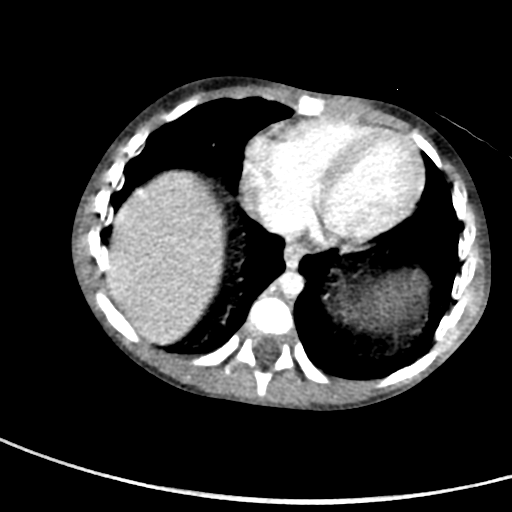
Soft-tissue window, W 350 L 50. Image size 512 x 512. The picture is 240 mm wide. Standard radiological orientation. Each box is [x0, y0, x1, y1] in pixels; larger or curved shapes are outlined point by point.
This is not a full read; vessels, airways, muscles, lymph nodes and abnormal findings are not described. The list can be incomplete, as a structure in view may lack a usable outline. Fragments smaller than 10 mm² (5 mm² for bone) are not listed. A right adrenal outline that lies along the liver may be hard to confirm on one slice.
CT, axial slice, female, 4 years old, contrast given.
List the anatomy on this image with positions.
Spinal canal: [254, 338, 280, 363]. Right lung: outline 249,99 260,100 267,106 282,107 288,115 271,121 246,139 241,146 234,178 199,163 169,163 150,171 117,202 126,183 127,167 141,154 153,134 203,104 215,100; outline 255,226 282,243 279,257 283,263 283,268 262,289 253,296 250,295 248,297 249,302 243,320 237,327 229,332 230,324 240,307 243,296 248,290 245,286 245,283 249,281 246,275 246,263 255,253 254,250 250,249 255,241. Left lung: outline 314,256 328,261 316,294 316,303 313,309 317,314 320,339 349,356 352,364 361,369 361,373 357,376 337,374 326,370 308,355 300,337 296,324 296,303 308,284 308,278 301,265 305,260; outline 428,160 439,171 447,187 457,224 455,271 444,300 437,292 438,284 430,268 410,254 405,245 393,243 391,240 420,207 428,179 426,165. Heart: outline 302,118 338,119 379,126 402,135 417,150 424,171 420,194 408,213 377,239 358,247 325,249 274,233 246,209 242,199 242,174 248,145 264,129. Esophagus: [285, 243, 305, 265]. The liver is at outline 170,172 196,174 221,194 233,214 235,249 231,274 219,297 185,335 171,343 157,344 138,333 116,305 109,282 109,254 114,225 125,203 145,184. Spleen at [374, 278, 406, 323]. Skeleton at outline 97,228 99,236 99,246 101,248 105,248 108,254 108,268 103,270 100,269 97,259 90,252 87,240 90,231 94,231; [94, 190, 112, 225]; outline 99,293 103,294 109,300 114,308 130,325 137,337 137,341 128,339 110,323 106,314 97,302 96,296; [106, 160, 123, 189]; [123, 131, 147, 155]; [165, 100, 197, 120]; outline 235,335 238,337 237,346 221,361 212,365 201,365 194,363 201,357 206,356 221,348; [225, 368, 229, 373]; [237, 339, 255, 365]; [250, 295, 291, 334]; [255, 371, 271, 395]; [275, 345, 292, 369]; outline 298,343 301,345 305,355 311,364 327,380 326,382 314,381 306,375 295,356 294,351; [298, 96, 323, 115]; outline 437,348 440,348 440,351 426,367 415,375 395,383 384,386 380,385 385,379 393,373 412,365; outline 414,133 421,136 434,149 439,158 441,164 440,166 438,166 415,142 412,137; outline 456,184 462,195 465,192 466,212 469,214 475,229 475,235 469,250 476,260 473,275 461,294 463,296 467,293 469,295 469,300 456,322 454,329 452,331 448,329 443,336 444,339 440,341 436,338 436,331 443,317 448,316 460,300 452,294 454,280 456,277 459,278 462,275 462,268 470,256 468,254 462,258 459,253 459,242 464,239 465,229 467,227 469,232 472,230 468,221 464,218 460,218 454,207 453,196. Outer skin contour at outline 221,76 264,78 311,90 388,102 431,124 461,159 485,215 491,253 489,295 478,323 465,341 439,368 416,385 369,405 330,411 273,408 215,399 180,389 139,366 107,337 91,315 76,284 70,255 72,223 88,179 115,137 144,108 180,86.